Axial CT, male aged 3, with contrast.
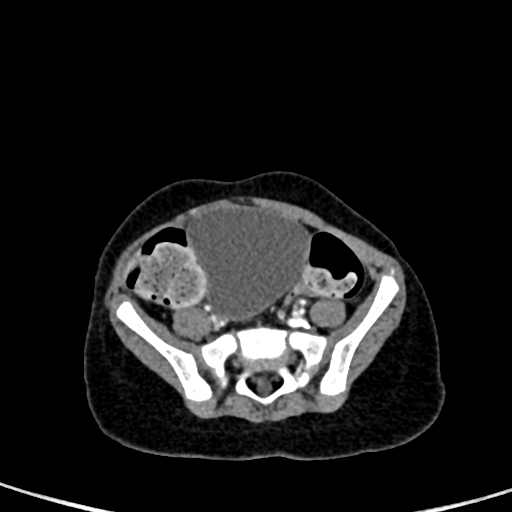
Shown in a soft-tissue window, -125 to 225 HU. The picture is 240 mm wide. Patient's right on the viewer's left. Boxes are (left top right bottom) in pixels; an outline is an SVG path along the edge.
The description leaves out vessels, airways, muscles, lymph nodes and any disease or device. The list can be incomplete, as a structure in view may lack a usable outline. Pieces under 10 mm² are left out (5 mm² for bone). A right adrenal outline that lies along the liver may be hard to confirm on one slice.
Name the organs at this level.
Large intestine and urinary bladder.
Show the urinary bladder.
Outline M224 206L253 207L286 216L300 224L307 234V251L300 277L268 306L240 320H228L216 314L206 293V277L192 252L188 235L189 223L195 216Z; about 22.5 cm² on this slice.
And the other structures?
Large intestine: outline M167 224H178L185 228L189 250L205 278L201 300L178 309L146 300L124 289L121 283L124 265L130 255Z; outline M318 230H325L338 236L356 252L365 268V284L353 299L298 295L284 307L285 297L304 273L310 236Z; about 19.1 cm² on this slice
Skeleton: outline M124 302H128L131 305L145 325L163 342L192 356L198 375L208 385L211 392V395L207 399L195 400L187 397L176 371L166 357L117 315L119 307Z; outline M227 334L231 335L235 340L236 348L228 354L223 361L222 378L216 373L215 368L206 362L202 355V348Z; outline M281 369H285L296 382L304 373L308 375V379L303 385H299L292 391L280 394L270 402L266 403L248 395L239 393L236 389V385L242 377L246 387L249 390L259 398H266L273 394L283 385L284 378L280 372Z; (238 328 286 359); outline M294 332L309 334L312 336L322 337L325 339V346L323 348L321 357L316 363L307 367V361L304 353L299 348H295L290 344L289 337Z; outline M384 276L391 277L394 280L398 287L397 291L356 346L348 366L344 389L333 395L322 393L320 387L321 382L330 367L336 344L353 332L363 321L374 302Z
Outer skin contour: outline M269 171L303 174L327 187L378 227L412 268L425 291L437 330L444 383V400L438 416L424 432L398 447L325 461L180 459L142 453L116 443L102 432L90 411L83 375L84 343L94 277L106 243L132 209L163 186L195 178L234 180Z